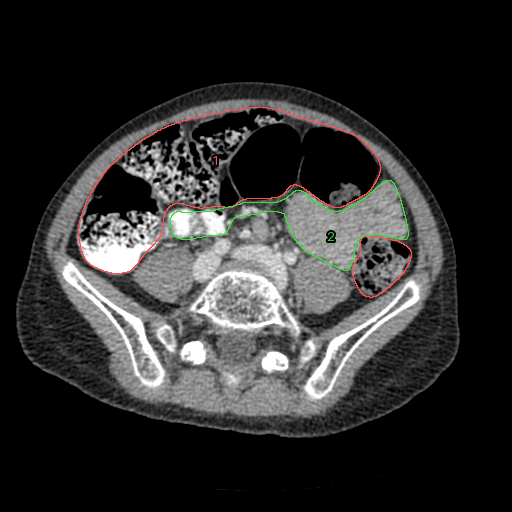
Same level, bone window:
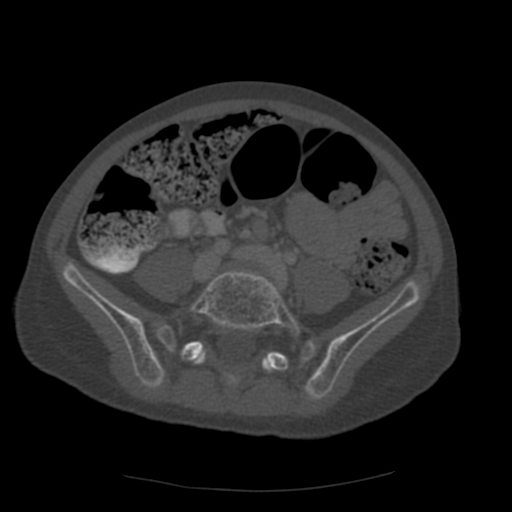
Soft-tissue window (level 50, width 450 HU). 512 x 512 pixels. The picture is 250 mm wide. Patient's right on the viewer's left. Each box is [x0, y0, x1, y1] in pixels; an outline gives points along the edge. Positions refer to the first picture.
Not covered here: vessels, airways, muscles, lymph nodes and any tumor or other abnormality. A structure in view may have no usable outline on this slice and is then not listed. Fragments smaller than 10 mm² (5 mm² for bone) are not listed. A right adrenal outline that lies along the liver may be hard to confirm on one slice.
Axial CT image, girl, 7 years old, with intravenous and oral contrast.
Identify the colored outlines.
1: large intestine
2: small intestine
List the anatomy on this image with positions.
Large intestine: outline 249,107 280,110 356,135 379,161 380,172 375,183 366,194 341,207 332,207 295,184 278,197 247,198 232,207 199,208 175,203 164,214 161,235 130,271 111,273 93,267 85,260 78,236 80,216 96,182 114,161 145,137 168,125; outline 363,236 398,240 411,251 409,263 399,278 384,291 372,297 365,296 360,292 352,275 352,266 359,255 360,240
Small intestine: outline 385,180 391,180 397,189 408,236 406,239 378,234 362,236 355,245 347,270 304,250 294,239 284,214 277,211 235,217 222,235 181,239 171,232 170,217 176,211 210,211 242,202 276,202 295,190 305,192 329,210 338,211 357,203
Bones: outline 70,263 105,298 141,321 147,342 163,370 163,377 157,386 150,387 146,385 135,373 126,343 120,331 108,316 65,279 63,271; [158, 326, 173, 349]; [182, 342, 205, 363]; outline 229,271 263,277 287,309 297,328 293,330 277,323 268,323 253,329 229,327 196,311 193,308 194,303 219,275; [262, 352, 287, 370]; [300, 342, 314, 362]; outline 408,282 413,282 417,286 418,299 384,321 362,340 344,361 330,389 324,395 321,397 311,396 306,391 305,386 324,359 332,340 356,328 381,311 400,293
Skin surface: outline 228,82 296,86 344,105 372,124 403,152 441,208 456,260 459,303 457,351 430,386 377,419 339,433 309,438 246,434 157,420 113,407 87,395 35,365 20,344 15,323 16,297 40,219 62,183 102,140 126,122 186,92